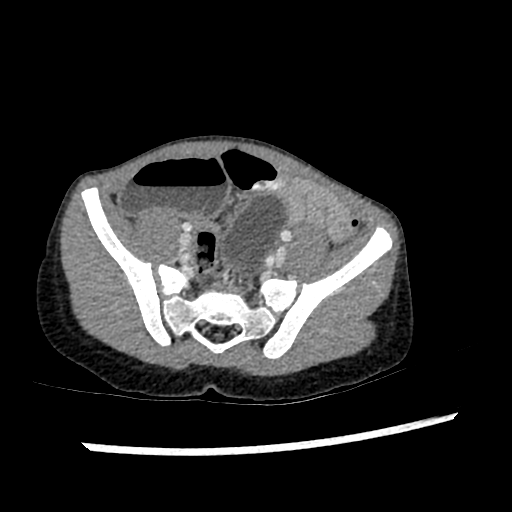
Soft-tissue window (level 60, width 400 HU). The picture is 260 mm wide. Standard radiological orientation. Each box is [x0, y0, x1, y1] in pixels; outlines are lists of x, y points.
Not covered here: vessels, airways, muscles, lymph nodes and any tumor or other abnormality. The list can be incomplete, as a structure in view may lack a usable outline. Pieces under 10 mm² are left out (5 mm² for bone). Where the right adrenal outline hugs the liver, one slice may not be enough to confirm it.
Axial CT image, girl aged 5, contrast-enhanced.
On this slice:
Small intestine at outline 231,147 245,148 334,190 361,220 359,233 344,243 332,245 326,231 315,223 304,221 289,225 279,235 280,246 276,253 267,256 266,269 253,277 251,289 238,292 212,278 210,273 218,267 223,227 244,195 239,189 231,190 225,209 215,219 190,222 167,210 125,216 118,209 121,185 142,164 170,156 214,156. The large intestine is at outline 205,221 217,222 219,225 220,237 217,250 217,264 214,269 208,272 205,281 200,283 196,279 191,263 192,227 195,224. The skeleton is at outline 94,187 98,191 107,222 121,244 134,257 151,264 156,293 159,298 161,322 169,337 167,345 162,345 156,341 146,328 127,276 104,247 91,224 81,193; outline 161,264 176,269 184,274 187,278 186,284 177,293 164,293 164,287 162,285 160,275 158,273 158,268; outline 209,292 237,295 249,310 265,308 275,321 262,337 245,339 216,353 197,340 189,330 180,334 175,332 164,313 165,300 177,296 182,300 192,302 with a hole 201,318 218,325 238,323 243,330 229,341 215,344 209,342 195,329 195,323; outline 268,280 295,282 295,287 293,289 295,295 290,304 282,310 275,311 271,306 266,303 266,299 261,291 261,286 264,282; outline 378,227 383,228 389,234 392,242 391,247 365,269 326,296 312,310 291,345 280,356 267,357 264,354 264,347 279,329 285,315 297,300 304,286 313,284 341,269 361,251. Outer skin contour: outline 198,136 247,139 280,148 392,212 404,237 413,305 411,343 400,362 365,381 309,400 255,402 217,394 162,399 114,388 65,357 50,343 38,317 36,284 50,227 70,186 88,172 132,160 177,140.